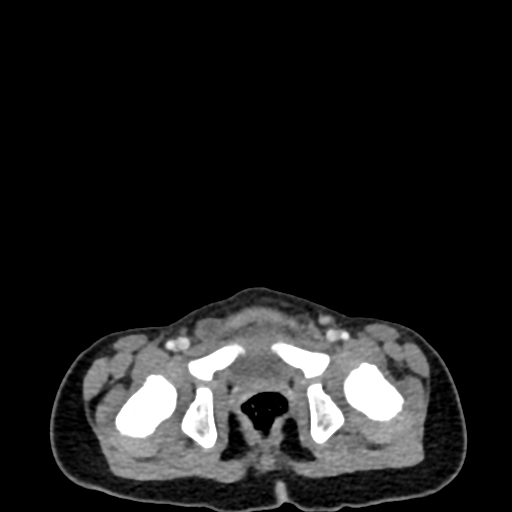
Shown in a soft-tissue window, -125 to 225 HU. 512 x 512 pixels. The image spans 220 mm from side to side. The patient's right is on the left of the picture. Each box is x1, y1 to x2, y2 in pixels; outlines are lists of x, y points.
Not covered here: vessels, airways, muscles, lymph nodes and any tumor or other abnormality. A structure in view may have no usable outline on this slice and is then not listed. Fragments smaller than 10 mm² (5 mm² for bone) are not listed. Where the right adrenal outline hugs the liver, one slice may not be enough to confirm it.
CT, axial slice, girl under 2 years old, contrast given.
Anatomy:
Urinary bladder: outline [248, 353, 268, 353, 282, 359, 286, 365, 286, 372, 284, 377, 274, 379, 242, 377, 233, 375, 231, 369, 236, 359, 240, 355]; x1=238 y1=322 x2=284 y2=336. The rectum is at outline [261, 388, 279, 389, 289, 397, 291, 402, 288, 415, 277, 430, 273, 441, 268, 445, 261, 445, 256, 440, 244, 422, 238, 408, 239, 402, 244, 395]. Right proximal femur at outline [151, 375, 160, 375, 173, 386, 176, 392, 175, 405, 171, 414, 164, 418, 149, 434, 143, 437, 134, 437, 121, 431, 116, 426, 115, 419, 126, 401]. Left proximal femur: outline [363, 362, 377, 367, 383, 377, 403, 399, 403, 406, 400, 411, 387, 420, 370, 419, 346, 400, 343, 387, 344, 381, 348, 374]. Other bones: outline [200, 387, 206, 387, 209, 389, 212, 397, 212, 415, 216, 430, 216, 438, 214, 444, 208, 448, 205, 448, 182, 429, 182, 421, 184, 416, 195, 400, 197, 390]; outline [234, 345, 239, 346, 242, 350, 225, 367, 215, 370, 212, 373, 211, 378, 209, 380, 200, 379, 190, 372, 188, 367, 190, 362, 203, 358, 223, 347]; outline [280, 343, 291, 345, 309, 352, 324, 354, 329, 358, 329, 361, 324, 370, 319, 375, 306, 377, 302, 369, 289, 364, 272, 348, 275, 344]; outline [318, 383, 321, 385, 322, 391, 330, 398, 341, 412, 343, 417, 342, 424, 321, 443, 317, 442, 311, 434, 310, 404, 307, 394, 308, 388, 312, 384]. Skin surface at outline [250, 288, 278, 290, 347, 314, 394, 322, 424, 338, 445, 363, 463, 410, 467, 443, 455, 476, 442, 489, 427, 497, 361, 507, 347, 506, 336, 511, 303, 511, 290, 503, 271, 511, 216, 511, 205, 507, 138, 503, 93, 491, 69, 479, 54, 458, 50, 443, 50, 416, 60, 383, 76, 358, 109, 334, 130, 328, 171, 324, 197, 308].